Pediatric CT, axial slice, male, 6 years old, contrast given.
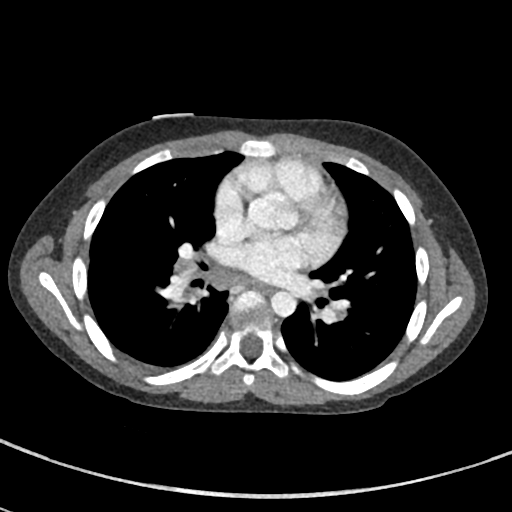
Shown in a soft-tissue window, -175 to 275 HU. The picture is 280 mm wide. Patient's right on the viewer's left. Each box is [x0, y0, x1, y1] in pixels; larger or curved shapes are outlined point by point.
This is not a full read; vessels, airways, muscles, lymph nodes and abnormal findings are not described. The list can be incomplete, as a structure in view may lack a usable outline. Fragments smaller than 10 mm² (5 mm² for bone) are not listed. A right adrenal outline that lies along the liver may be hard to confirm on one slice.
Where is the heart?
Outline 274,156 295,156 317,164 333,181 345,206 346,230 339,245 325,262 301,275 273,276 250,269 236,261 217,236 216,198 224,178 241,164; about 38.4 cm² on this slice.
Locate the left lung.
Outline 325,162 336,162 369,176 393,196 412,233 418,284 413,310 395,350 367,373 343,381 325,379 304,369 290,355 280,331 283,319 301,302 313,306 317,299 327,294 326,287 310,274 333,255 346,231 344,202 324,169 with a hole 330,301 341,301 344,310 338,320 326,323 315,315 313,307 321,308; about 51.9 cm² on this slice.
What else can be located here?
Spinal canal: [240, 334, 262, 357]
Right lung: outline 225,152 238,154 241,160 221,177 213,191 213,234 200,243 182,241 175,250 177,256 171,265 168,282 164,285 156,283 152,291 165,301 163,307 166,310 175,312 167,326 169,331 187,305 194,307 198,315 204,299 210,299 211,290 224,293 222,300 227,310 205,348 190,359 173,365 158,365 139,359 110,340 94,312 88,290 94,233 110,201 133,176 171,160 206,158 with a hole 169,214 176,223 174,230 167,222; about 58.3 cm² on this slice
Esophagus: [251, 282, 273, 295]
Skeleton: outline 42,272 48,274 53,280 69,308 71,314 79,325 79,329 76,328 70,322 64,309 54,294 41,284 39,280 39,275; [72, 258, 86, 298]; outline 100,201 104,203 103,211 92,232 88,237 85,238 84,228 88,214 94,205; outline 85,316 89,316 104,335 111,349 111,353 114,358 113,360 107,358 95,346 85,327; [134, 150, 171, 172]; outline 222,332 225,336 226,343 203,371 195,373 190,377 180,381 168,384 153,384 146,380 146,378 149,377 156,377 177,370 199,359 210,350; outline 248,327 251,329 241,335 239,339 238,350 246,363 250,366 252,365 263,351 264,341 257,334 254,328 263,331 269,330 271,333 271,344 273,351 287,367 286,375 280,377 266,367 252,369 241,367 233,363 218,374 212,371 213,364 230,347 232,335 235,332 242,332; [235, 292, 262, 309]; [241, 140, 273, 156]; [244, 375, 253, 384]; [276, 337, 285, 349]; outline 392,362 394,362 396,365 386,378 373,387 357,394 335,393 324,389 319,386 315,381 316,378 318,378 336,383 349,382 370,374; [346, 158, 367, 173]; outline 395,190 398,190 402,193 411,205 414,213 413,223 409,222 400,208 394,195; outline 422,301 425,303 426,306 423,323 417,335 412,340 410,340 406,332 407,327 416,306; [416, 248, 428, 283]; outline 456,297 461,298 459,306 450,314 447,315 437,326 429,339 425,343 422,343 421,340 436,316 446,305
Outer skin contour: outline 176,113 343,120 376,128 408,146 437,175 461,208 483,262 487,283 485,314 464,351 436,375 385,403 365,411 342,414 205,412 152,407 99,388 63,362 37,337 12,299 8,264 18,234 41,200 95,146 124,128 155,116